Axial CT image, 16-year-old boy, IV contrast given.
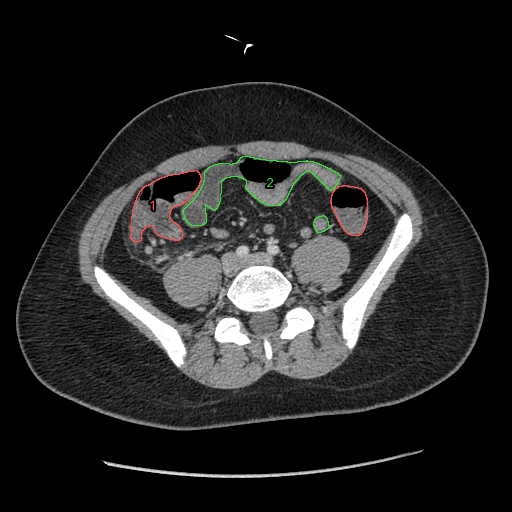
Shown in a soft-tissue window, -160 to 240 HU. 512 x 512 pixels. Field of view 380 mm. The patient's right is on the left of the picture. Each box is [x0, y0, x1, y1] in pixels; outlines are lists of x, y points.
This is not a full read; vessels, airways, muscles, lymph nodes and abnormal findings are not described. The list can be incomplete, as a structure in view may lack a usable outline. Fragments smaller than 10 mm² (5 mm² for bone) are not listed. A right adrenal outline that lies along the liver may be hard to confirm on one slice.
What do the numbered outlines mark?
1: large intestine
2: small intestine
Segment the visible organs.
Large intestine: outline 193,170 197,170 201,177 198,187 186,201 174,206 169,215 181,228 182,237 179,240 162,237 149,225 142,231 140,241 132,240 130,238 131,216 139,191 161,177; [330, 185, 367, 235]
Small intestine: outline 242,156 288,162 313,161 337,172 340,178 330,190 311,172 306,171 293,184 280,205 268,205 259,201 245,188 244,179 237,176 227,177 221,182 217,208 213,210 205,206 206,222 202,225 189,224 184,217 183,209 199,191 204,180 204,171 214,164 235,163; [313, 215, 329, 232]
Bones: outline 96,268 103,271 129,298 177,332 185,351 181,357 183,361 182,363 177,365 156,335 141,320 106,293 98,283 95,276 94,271; [215, 318, 249, 345]; [227, 266, 291, 311]; [264, 341, 271, 358]; [281, 307, 313, 339]; outline 405,214 409,217 411,222 411,239 391,263 373,291 363,312 355,343 350,347 344,337 342,328 344,306 365,283 382,260 392,240 398,222
Skin surface: outline 242,82 288,84 332,101 416,160 452,195 479,237 488,270 483,321 468,357 442,382 393,405 356,413 208,429 180,431 139,425 104,415 55,393 28,366 16,330 20,292 55,221 106,146 139,113 176,94